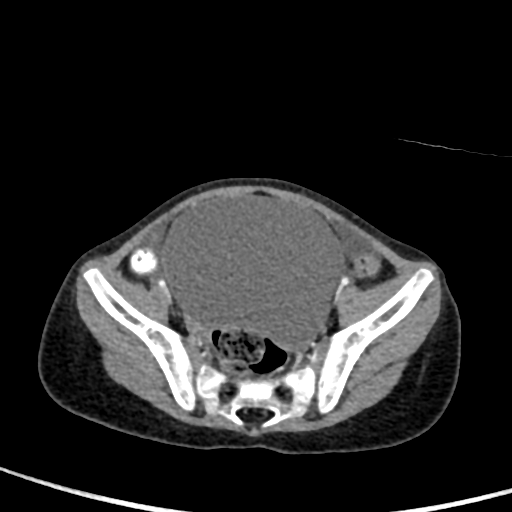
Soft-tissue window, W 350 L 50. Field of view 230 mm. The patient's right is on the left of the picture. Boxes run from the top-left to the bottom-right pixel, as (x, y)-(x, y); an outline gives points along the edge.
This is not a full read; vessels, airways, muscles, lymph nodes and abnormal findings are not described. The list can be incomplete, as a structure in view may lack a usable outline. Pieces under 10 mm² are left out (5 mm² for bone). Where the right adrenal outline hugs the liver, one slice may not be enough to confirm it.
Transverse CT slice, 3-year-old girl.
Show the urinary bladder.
Outline (228, 194) (278, 198) (311, 208) (326, 221) (339, 242) (343, 253) (339, 278) (323, 323) (304, 348) (290, 347) (243, 324) (191, 321) (174, 297) (161, 263) (161, 248) (170, 226) (194, 204).
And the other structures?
- Small intestine: outline (161, 224) (165, 224) (166, 227) (159, 246) (160, 268) (158, 272) (146, 278) (138, 277) (132, 274) (128, 269) (128, 260) (131, 254) (140, 242) (150, 232)
- Large intestine: outline (211, 325) (239, 325) (261, 332) (286, 347) (292, 354) (291, 359) (282, 371) (268, 377) (249, 377) (228, 373) (220, 367) (209, 343) (207, 329); outline (365, 249) (372, 249) (377, 251) (381, 255) (382, 259) (381, 268) (378, 274) (370, 279) (365, 279) (357, 276) (353, 269) (354, 255) (357, 252)
- Bones: outline (91, 269) (98, 271) (133, 308) (172, 330) (178, 336) (189, 362) (187, 377) (193, 391) (191, 408) (184, 408) (176, 400) (162, 368) (145, 342) (113, 317) (97, 299) (85, 277); outline (205, 366) (222, 377) (216, 391) (216, 399) (219, 405) (233, 401) (245, 384) (267, 384) (271, 388) (272, 397) (278, 402) (287, 404) (292, 400) (293, 393) (286, 381) (287, 377) (308, 368) (313, 372) (313, 392) (306, 409) (297, 415) (285, 417) (269, 424) (268, 422) (275, 414) (272, 409) (245, 406) (235, 411) (239, 420) (236, 422) (222, 413) (207, 408) (205, 398) (198, 391) (200, 371); outline (422, 270) (430, 273) (431, 280) (415, 304) (400, 320) (375, 337) (363, 349) (353, 364) (337, 401) (329, 410) (323, 411) (319, 401) (321, 376) (333, 337) (373, 313)
- Skin surface: outline (234, 177) (273, 178) (318, 192) (423, 252) (439, 267) (459, 314) (460, 365) (448, 405) (427, 430) (398, 445) (349, 453) (290, 455) (260, 450) (193, 449) (135, 437) (98, 425) (66, 410) (49, 395) (39, 375) (38, 349) (50, 307) (74, 263) (87, 251) (126, 229) (176, 194) (204, 182)